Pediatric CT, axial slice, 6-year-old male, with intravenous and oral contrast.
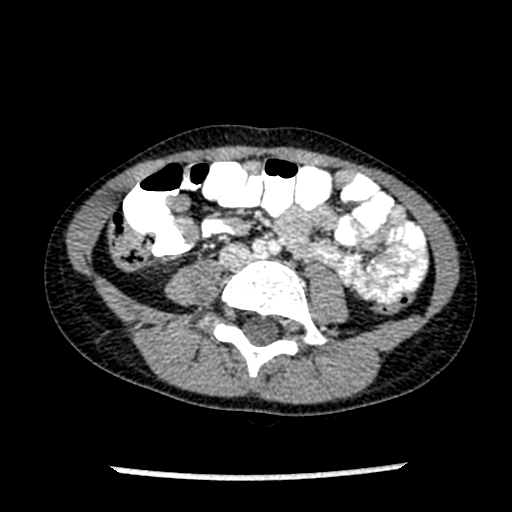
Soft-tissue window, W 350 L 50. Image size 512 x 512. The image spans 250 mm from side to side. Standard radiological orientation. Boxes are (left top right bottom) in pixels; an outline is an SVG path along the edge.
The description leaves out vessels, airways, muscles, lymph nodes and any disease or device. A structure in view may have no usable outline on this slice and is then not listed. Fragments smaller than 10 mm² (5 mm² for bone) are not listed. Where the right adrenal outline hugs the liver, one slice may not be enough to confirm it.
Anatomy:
Large intestine at outline M117 209L121 212L125 222L131 228L142 234L152 233L155 235L147 262L143 267L134 271H128L116 265L109 253L107 242L108 219L110 214Z; outline M409 292H413L415 294V299L406 307L398 311L393 313H378L375 312L372 308L374 304L394 299Z. Small intestine at outline M234 155L272 156L313 166H349L359 171L392 196L420 225L428 248V262L419 283L396 295L370 300L321 261L302 259L261 233L231 237L183 252L154 254L152 249L157 234L139 230L126 217L123 200L128 193L169 162Z. Bones at outline M220 324L227 327L231 326L237 328L242 332L247 340L256 347L267 346L279 340H287L293 341L296 344L297 351L293 354L279 353L274 355L258 368L255 376H251L246 359L237 346L231 341L219 340L214 335V330Z; outline M254 262H277L293 271L299 282L303 284L301 287L310 319L325 339L323 343H309L305 339L308 330L300 320L279 314L262 315L255 310L230 305L222 298L224 289L232 277L248 263Z. Skin surface: outline M216 124L300 127L333 136L398 170L446 210L469 247L475 268L477 296L469 333L459 352L441 372L414 391L390 401L330 416L289 419L207 409L178 401L104 371L69 343L54 321L44 286L48 241L64 210L101 176L147 148L181 132Z.